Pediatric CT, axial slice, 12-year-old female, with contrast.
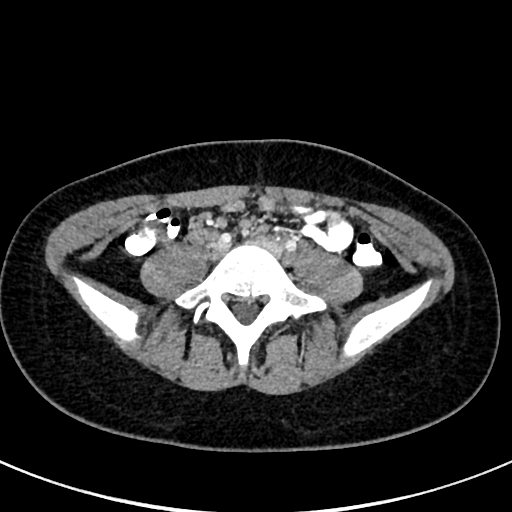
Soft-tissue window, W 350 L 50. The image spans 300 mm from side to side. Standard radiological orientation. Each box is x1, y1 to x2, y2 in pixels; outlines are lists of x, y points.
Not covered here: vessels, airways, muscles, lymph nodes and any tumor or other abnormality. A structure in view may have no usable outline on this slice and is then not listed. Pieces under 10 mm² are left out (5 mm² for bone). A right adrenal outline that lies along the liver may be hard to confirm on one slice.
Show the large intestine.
Outline [164, 206, 170, 206, 180, 218, 180, 230, 177, 236, 173, 240, 142, 255, 134, 255, 130, 253, 125, 247, 125, 240, 131, 231, 142, 218]; outline [363, 229, 366, 229, 371, 233, 377, 249, 382, 254, 383, 262, 376, 267, 362, 267, 356, 265, 352, 261, 352, 252, 354, 248, 356, 233]; 9.3 cm².
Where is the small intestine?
At x1=220 y1=200 x2=245 y2=213; outline [260, 195, 285, 203, 320, 209, 332, 208, 339, 211, 345, 216, 353, 229, 350, 244, 346, 248, 337, 251, 323, 249, 311, 237, 302, 233, 301, 226, 303, 219, 299, 215, 261, 211, 257, 205]; 9.1 cm².
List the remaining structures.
Bones: outline [75, 278, 132, 311, 137, 316, 134, 327, 136, 336, 129, 340, 123, 339, 104, 323, 90, 309, 81, 296, 79, 288, 74, 279]; outline [245, 245, 259, 247, 271, 254, 299, 290, 318, 297, 325, 307, 297, 317, 290, 314, 284, 320, 268, 324, 250, 346, 247, 362, 241, 364, 233, 340, 216, 322, 206, 317, 208, 306, 194, 321, 198, 306, 211, 301, 207, 294, 191, 307, 180, 305, 176, 300, 203, 282, 229, 252] with a hole [226, 291, 243, 296, 266, 293, 270, 300, 256, 319, 244, 326, 220, 299]; outline [428, 282, 430, 283, 424, 298, 407, 318, 357, 353, 352, 355, 346, 353, 344, 347, 352, 330, 360, 320, 368, 314, 403, 299]
Skin surface: outline [265, 138, 315, 142, 365, 158, 444, 203, 470, 227, 491, 265, 500, 310, 497, 352, 478, 392, 454, 414, 404, 437, 342, 449, 274, 453, 205, 451, 131, 439, 86, 425, 50, 404, 25, 378, 1, 338, 1, 258, 25, 216, 58, 188, 146, 154, 198, 142]